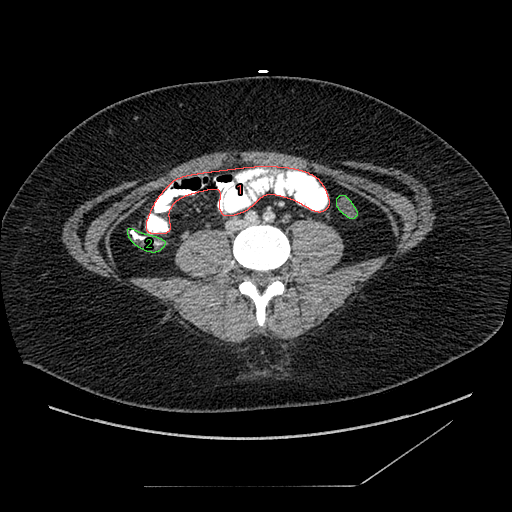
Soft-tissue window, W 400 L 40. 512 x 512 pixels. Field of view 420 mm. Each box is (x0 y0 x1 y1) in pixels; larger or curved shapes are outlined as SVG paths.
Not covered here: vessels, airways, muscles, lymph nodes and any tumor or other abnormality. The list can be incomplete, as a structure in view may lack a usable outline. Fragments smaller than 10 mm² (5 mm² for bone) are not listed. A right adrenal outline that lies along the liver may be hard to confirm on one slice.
Pediatric CT, axial slice, boy aged 16, IV and oral contrast given.
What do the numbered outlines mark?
1: small intestine
2: large intestine
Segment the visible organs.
[{"structure": "large intestine", "location": ["outline M128 228H132L139 232L161 238L165 241V244L158 251H146L135 245L130 240L127 234Z", "(336 195 357 218)"]},
{"structure": "small intestine", "location": ["outline M254 166L288 167L312 174L326 190L328 207L318 212L292 199L267 194L243 212L223 215L219 209V191L208 189L186 195L172 205L168 214L170 229L166 233H150L146 230V220L154 202L173 180L191 174Z"]},
{"structure": "bones", "location": ["(234 226 289 269)", "outline M243 282H250L260 295H262L268 287L274 282H280L283 285V290L280 293L272 296L268 300L265 307V318L261 324L258 322L256 318V307L253 300L247 294L243 293L240 290V285Z"]},
{"structure": "skin surface", "location": ["outline M258 74L323 80L372 96L420 122L475 167L499 199L510 221V290L496 332L466 356L384 393L317 407L219 415H182L128 407L81 391L29 366L16 344L2 295L0 240L4 214L37 164L82 121L120 100L176 84L208 83Z"]}]